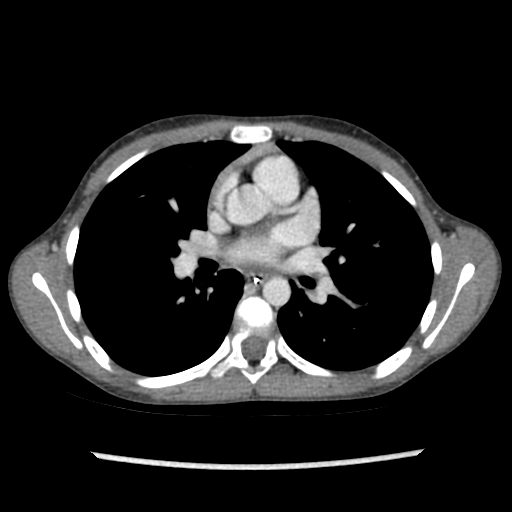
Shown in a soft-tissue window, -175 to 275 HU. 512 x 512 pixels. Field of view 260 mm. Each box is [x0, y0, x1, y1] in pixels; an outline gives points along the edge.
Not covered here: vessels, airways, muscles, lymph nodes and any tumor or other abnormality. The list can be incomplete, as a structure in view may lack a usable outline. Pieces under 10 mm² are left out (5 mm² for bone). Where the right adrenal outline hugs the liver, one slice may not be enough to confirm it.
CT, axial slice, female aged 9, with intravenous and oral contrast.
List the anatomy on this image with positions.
| Label | Position |
|---|---|
| Right lung | outline 215,140 248,147 217,174 207,197 206,227 193,228 185,239 178,239 179,253 170,261 179,280 192,280 198,262 203,258 215,262 219,270 236,270 243,278 241,296 227,332 207,358 165,375 136,373 118,364 106,352 82,315 74,285 74,258 80,228 102,190 141,159 177,144 |
| Heart | outline 270,150 283,152 294,160 315,190 319,210 317,238 320,262 312,273 289,273 259,263 224,263 212,249 208,209 214,190 233,168 |
| Vertebral canal | [241, 336, 266, 360] |
| Esophagus | [247, 271, 267, 285] |
| Left lung | outline 279,140 315,140 355,156 376,170 414,209 423,224 433,267 429,300 405,343 378,363 352,371 328,369 295,352 279,330 278,311 290,298 291,284 297,284 300,276 308,276 315,282 314,287 305,291 315,304 321,305 328,296 338,293 323,261 332,248 319,242 321,208 318,193 298,165 279,147 |
| Bone | outline 36,272 39,273 45,280 51,296 61,312 67,328 81,343 80,348 74,345 64,331 61,326 57,312 50,299 34,285 32,281 32,276; [65, 227, 78, 263]; [67, 290, 79, 321]; outline 85,336 88,336 95,341 104,351 108,358 108,365 110,367 109,369 106,369 101,366 90,353 84,342; outline 142,152 145,153 141,157 118,175 108,180 109,176 116,168 131,157; outline 226,337 229,340 228,352 218,360 204,375 195,377 182,383 157,388 146,387 138,383 139,380 168,376 197,366 212,356 222,345; outline 250,298 260,300 267,307 271,318 271,329 266,336 248,335 240,342 240,352 247,362 246,367 240,368 230,366 220,376 214,376 214,370 217,369 232,352 232,340 240,331 235,323 236,313; [232, 126, 270, 142]; outline 272,340 275,344 274,351 277,359 253,383 243,373 242,370 249,374 254,374 262,371 264,367 260,363 266,355 269,342; outline 280,337 282,338 285,344 299,357 325,370 330,374 310,374 293,364 278,350 278,340; outline 408,347 411,349 411,351 403,363 387,375 382,377 376,377 377,368 382,362 400,350; outline 384,172 388,173 395,178 411,194 415,202 414,204 406,199 396,189 384,176; [421, 300, 436, 332]; outline 467,263 472,264 474,267 474,272 472,276 460,288 450,312 433,341 427,347 424,347 423,343 425,339 437,327 450,306 456,292 460,273 462,268; [432, 243, 442, 273] |
| Body surface (skin) | outline 186,114 323,116 358,126 388,144 409,163 442,207 482,229 494,243 500,259 500,278 483,318 457,347 402,385 378,396 354,400 148,405 115,397 55,359 27,333 12,306 8,275 15,257 59,216 88,168 109,145 140,126 |